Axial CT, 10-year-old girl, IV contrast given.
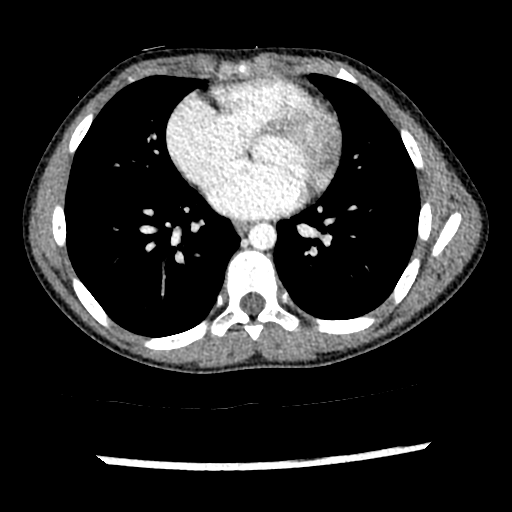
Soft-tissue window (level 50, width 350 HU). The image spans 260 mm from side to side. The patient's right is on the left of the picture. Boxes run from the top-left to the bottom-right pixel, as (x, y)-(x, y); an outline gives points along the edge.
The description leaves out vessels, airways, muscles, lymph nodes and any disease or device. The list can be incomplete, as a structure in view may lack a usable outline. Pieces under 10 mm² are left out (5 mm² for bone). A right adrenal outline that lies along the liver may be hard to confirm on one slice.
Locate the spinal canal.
At (242, 293)-(263, 314).
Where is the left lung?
Outline (313, 74) (348, 82) (375, 103) (401, 139) (413, 165) (419, 195) (415, 240) (399, 278) (378, 305) (346, 319) (326, 319) (303, 309) (282, 282) (274, 260) (278, 223) (313, 206) (320, 214) (324, 207) (318, 201) (334, 179) (342, 159) (344, 136) (338, 112) (310, 80) with a hole (332, 215) (339, 217) (328, 227) (334, 235) (331, 246) (320, 245) (315, 258) (305, 256) (303, 251) (313, 242) (302, 238) (295, 231) (295, 225) (305, 221) (320, 227) (321, 220).
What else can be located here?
- Right lung: outline (151, 76) (190, 78) (200, 82) (169, 113) (165, 122) (165, 149) (182, 179) (218, 216) (229, 221) (239, 237) (239, 244) (227, 260) (221, 286) (207, 314) (184, 331) (158, 336) (131, 331) (106, 312) (78, 276) (66, 240) (66, 193) (78, 147) (102, 109) (121, 90) with a hole (151, 131) (158, 135) (158, 139) (147, 144) (145, 138) with a hole (143, 207) (151, 207) (156, 212) (150, 218) (140, 211) with a hole (198, 217) (203, 217) (206, 224) (192, 234) (189, 222) with a hole (165, 221) (184, 227) (184, 245) (180, 248) (186, 259) (185, 266) (173, 260) (173, 250) (169, 247) (171, 231) (163, 225) with a hole (141, 223) (151, 223) (161, 229) (157, 234) (146, 236) (137, 229) with a hole (152, 239) (158, 245) (147, 254) (143, 247) with a hole (166, 254) (166, 293) (162, 303) (159, 264)
- Heart: outline (279, 74) (308, 80) (332, 107) (341, 131) (337, 167) (322, 193) (297, 213) (276, 220) (224, 216) (215, 211) (177, 169) (166, 142) (169, 118) (186, 96) (209, 84)
- Esophagus: (234, 220)-(250, 236)
- Bones: (52, 206)-(65, 244); (69, 115)-(91, 151); outline (75, 279) (83, 285) (102, 309) (105, 314) (105, 325) (100, 323) (80, 301) (74, 289) (73, 284); outline (202, 323) (204, 323) (206, 326) (203, 335) (185, 346) (169, 350) (156, 350) (146, 345) (146, 343) (152, 339) (179, 334) (194, 328); outline (242, 252) (256, 252) (264, 255) (270, 261) (276, 285) (275, 298) (278, 305) (297, 320) (294, 329) (286, 329) (274, 321) (260, 321) (258, 315) (265, 307) (266, 300) (257, 291) (249, 291) (239, 300) (239, 307) (247, 315) (248, 320) (245, 323) (233, 323) (220, 336) (212, 333) (213, 322) (229, 305) (230, 297) (227, 288) (229, 266) (233, 259); (218, 295)-(222, 305); (244, 325)-(262, 339); (282, 293)-(288, 302); (317, 317)-(373, 334); (337, 68)-(355, 82); outline (415, 259) (419, 263) (415, 278) (407, 293) (401, 300) (396, 302) (394, 296) (396, 285) (406, 268); outline (402, 131) (406, 131) (417, 144) (422, 159) (422, 165) (420, 167) (414, 164) (402, 139); (418, 204)-(431, 239); outline (455, 213) (458, 213) (460, 215) (460, 221) (457, 229) (442, 250) (437, 255) (434, 255) (434, 246) (447, 221)
- Skin surface: outline (156, 47) (327, 50) (353, 58) (389, 80) (415, 104) (448, 145) (485, 206) (487, 240) (468, 278) (437, 310) (402, 335) (359, 355) (315, 367) (188, 373) (140, 363) (90, 337) (60, 310) (32, 269) (23, 238) (24, 203) (44, 151) (76, 104) (118, 64)